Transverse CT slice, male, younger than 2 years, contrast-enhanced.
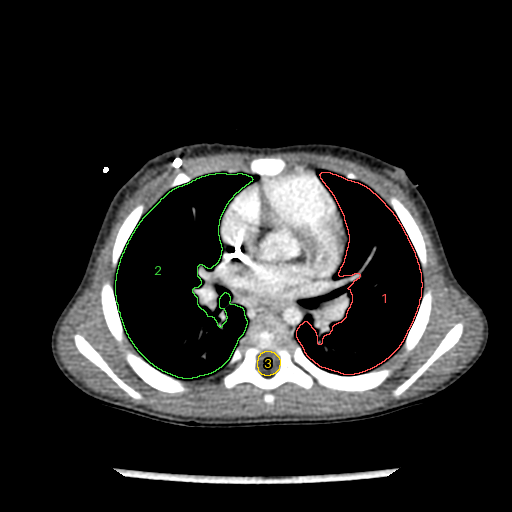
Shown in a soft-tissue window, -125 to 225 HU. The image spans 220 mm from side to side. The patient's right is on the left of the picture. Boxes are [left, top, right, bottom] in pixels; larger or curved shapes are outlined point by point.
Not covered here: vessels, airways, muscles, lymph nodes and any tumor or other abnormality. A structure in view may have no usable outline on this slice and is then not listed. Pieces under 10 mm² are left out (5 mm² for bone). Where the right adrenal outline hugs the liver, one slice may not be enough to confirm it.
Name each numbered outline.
1: left lung
2: right lung
3: spinal canal
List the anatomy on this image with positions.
Right lung: outline 215,173 242,173 253,179 226,205 218,226 222,247 220,258 211,268 201,264 197,267 201,284 192,291 198,305 208,316 214,317 220,327 227,317 224,309 219,307 219,298 224,292 228,293 229,302 243,308 247,324 229,359 221,367 208,374 182,378 150,363 128,337 116,302 116,273 132,233 160,199 178,186; 32.8 cm²
Heart: outline 287,174 311,174 323,184 337,206 345,232 345,247 332,276 312,294 295,299 264,299 231,283 221,225 231,203 245,189 260,180; 23.4 cm²
Esophagus: [253, 298, 280, 316]
Spinal canal: [257, 351, 280, 375]
Left lung: outline 321,172 358,182 375,193 401,224 421,272 419,305 403,341 384,361 354,374 319,366 306,355 296,337 299,325 307,321 315,330 320,344 332,326 346,316 352,301 347,288 360,275 338,275 349,235 334,196 320,178; 24.6 cm²
Bones: outline 77,335 81,336 93,348 120,380 140,396 138,398 131,396 106,372 86,357 78,349 76,345 75,336; outline 105,285 108,285 113,293 115,306 121,325 121,339 119,340 110,331 103,313 101,294; outline 139,206 141,206 142,208 139,218 129,234 116,261 114,262 113,248 118,232 127,217; outline 129,354 139,358 161,374 178,382 183,389 177,392 165,392 153,387 147,383 134,370 127,359; [173, 173, 189, 184]; outline 251,348 258,351 255,355 254,368 264,379 271,379 279,371 281,361 279,351 284,350 289,354 291,362 311,379 311,386 306,388 292,381 285,381 274,388 261,388 251,382 244,381 236,383 231,387 227,387 225,384 225,378 240,366 244,361 246,352; [233, 351, 240, 360]; [252, 159, 284, 175]; [260, 332, 272, 347]; [264, 394, 274, 403]; outline 297,348 300,349 302,354 312,364 320,370 329,374 343,377 352,377 384,370 386,370 388,373 379,384 369,389 361,391 334,389 322,384 315,376 295,360 294,353; [348, 173, 355, 177]; outline 393,199 397,200 406,209 418,227 425,246 426,259 424,263 418,255 405,227 394,208 392,203; outline 457,324 461,324 462,326 461,334 458,340 449,349 433,361 401,393 396,394 396,390 431,357 449,331; outline 428,293 431,297 428,321 417,343 411,349 408,349 406,341 408,334 416,319 422,301
Skin surface: outline 199,143 334,145 369,154 401,170 422,196 456,278 484,316 487,329 485,344 471,367 448,387 404,409 368,419 309,425 210,427 167,423 109,407 83,393 59,367 52,340 56,323 84,273 105,214 121,187 145,163 164,152